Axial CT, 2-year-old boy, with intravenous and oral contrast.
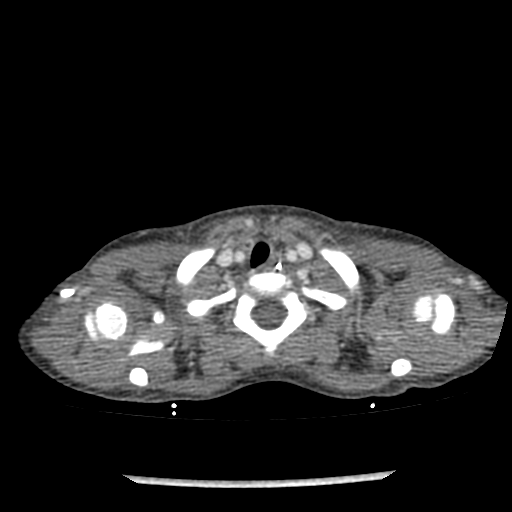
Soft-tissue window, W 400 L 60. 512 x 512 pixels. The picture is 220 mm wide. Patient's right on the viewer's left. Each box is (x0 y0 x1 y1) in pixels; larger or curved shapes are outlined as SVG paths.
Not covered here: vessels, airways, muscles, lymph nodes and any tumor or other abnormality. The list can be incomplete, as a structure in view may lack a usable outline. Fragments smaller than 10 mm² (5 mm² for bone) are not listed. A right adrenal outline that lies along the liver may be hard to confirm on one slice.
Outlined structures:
Spinal canal: (254 299 285 327). Esophagus at (265 259 286 272). The bones are at (85 303 126 339); (129 368 147 385); (130 340 162 355); outline M209 248L213 250V253L210 258L194 274L188 283L184 284L180 282L177 278V270L183 259L192 252Z; outline M232 288L235 289V296L233 298L212 305L204 314L200 316H194L187 310L188 304L195 299L209 300L227 292Z; outline M289 292H293L297 295L298 300L304 306L306 317L292 332L279 342L271 352H269L263 344L241 330L234 323L233 320L236 315L238 300L244 294L252 298L254 304L249 313L250 318L261 329L274 330L283 323L288 315V309L282 298Z; (249 272 290 292); (302 288 345 309); outline M323 249L342 252L351 260L355 266L358 275L357 283L352 288H350L346 284L341 276L322 255L321 251Z; (391 359 411 375); (414 294 454 333). The skin surface is at outline M252 204L297 206L337 218L395 228L433 244L484 278L501 296L505 311L489 356L476 369L458 379L391 397L340 399L275 382L251 385L203 401L168 399L159 403H126L77 391L49 377L26 356L20 342L24 321L57 284L103 246L137 230L176 224Z.